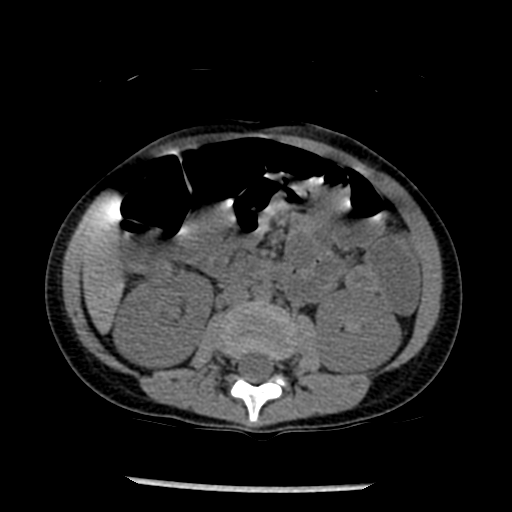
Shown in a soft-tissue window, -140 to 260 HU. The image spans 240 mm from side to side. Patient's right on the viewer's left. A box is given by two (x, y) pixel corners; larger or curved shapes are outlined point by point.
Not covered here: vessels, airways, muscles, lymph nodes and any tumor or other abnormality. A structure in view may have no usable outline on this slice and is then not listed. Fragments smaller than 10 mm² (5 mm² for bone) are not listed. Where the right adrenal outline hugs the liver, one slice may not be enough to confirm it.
Axial CT image, female aged 4.
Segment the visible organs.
- Liver: outline (114, 202) (117, 208) (122, 283) (111, 324) (103, 333) (96, 325) (88, 307) (82, 262) (86, 240) (94, 223) (100, 214)
- Right kidney: outline (179, 273) (204, 276) (214, 291) (211, 313) (195, 350) (183, 363) (172, 367) (147, 367) (129, 360) (113, 340) (114, 322) (122, 300) (146, 282)
- Large intestine: outline (241, 139) (271, 142) (263, 162) (265, 173) (231, 197) (203, 201) (189, 212) (181, 229) (171, 234) (176, 264) (172, 271) (152, 278) (128, 275) (122, 256) (119, 204) (129, 185) (143, 170) (159, 160); (344, 264)-(374, 289)
- Small intestine: outline (278, 141) (290, 142) (346, 162) (389, 199) (395, 209) (397, 223) (405, 227) (412, 238) (419, 263) (420, 298) (411, 315) (394, 311) (378, 289) (371, 267) (361, 260) (351, 264) (337, 285) (316, 303) (300, 307) (283, 296) (273, 279) (246, 271) (241, 260) (225, 265) (213, 263) (206, 267) (192, 267) (179, 259) (176, 238) (195, 208) (208, 202) (232, 200) (260, 181) (267, 174) (268, 156)
- Duodenum: (209, 263)-(243, 278)
- Left kidney: outline (347, 289) (366, 290) (380, 296) (397, 320) (402, 335) (401, 343) (395, 355) (379, 367) (363, 371) (337, 371) (325, 367) (319, 360) (317, 308) (328, 294)
- Bones: outline (279, 378) (283, 382) (283, 384) (280, 385) (281, 393) (277, 397) (267, 399) (260, 406) (257, 412) (256, 419) (252, 421) (250, 419) (248, 407) (244, 400) (240, 397) (232, 395) (231, 393) (234, 384) (238, 380) (243, 380) (248, 384) (257, 387) (269, 382) (275, 383) (276, 380)
- Skin surface: outline (206, 120) (305, 122) (333, 130) (360, 142) (392, 164) (433, 207) (447, 229) (457, 255) (461, 274) (461, 317) (445, 362) (429, 384) (412, 399) (370, 421) (341, 429) (238, 433) (202, 429) (119, 407) (93, 391) (74, 372) (54, 338) (44, 299) (46, 266) (58, 229) (81, 197) (119, 164) (155, 140)